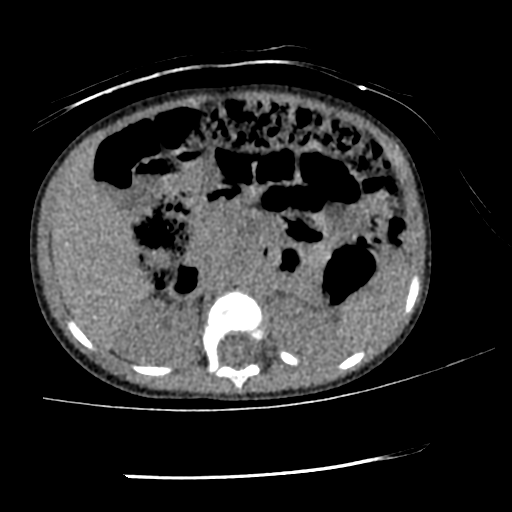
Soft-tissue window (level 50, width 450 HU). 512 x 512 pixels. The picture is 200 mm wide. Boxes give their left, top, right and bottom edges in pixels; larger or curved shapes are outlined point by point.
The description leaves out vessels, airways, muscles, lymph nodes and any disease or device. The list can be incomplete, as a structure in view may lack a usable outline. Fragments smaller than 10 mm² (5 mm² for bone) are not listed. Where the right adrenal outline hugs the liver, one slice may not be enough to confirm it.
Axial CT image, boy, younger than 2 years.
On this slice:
- Spinal canal: outline (236, 332) (248, 335) (252, 339) (255, 347) (255, 358) (252, 362) (242, 368) (234, 368) (225, 365) (219, 356) (218, 346) (221, 339) (227, 334)
- Liver: outline (90, 145) (93, 146) (91, 182) (117, 223) (144, 280) (143, 296) (106, 347) (90, 338) (68, 310) (51, 249) (52, 213) (57, 194) (75, 162)
- Spleen: outline (406, 264) (410, 267) (409, 286) (405, 305) (397, 323) (384, 336) (366, 347) (357, 349) (347, 347) (337, 330) (337, 319) (342, 307) (380, 276)
- Pancreas: outline (216, 212) (231, 215) (236, 223) (237, 230) (232, 246) (231, 260) (227, 264) (221, 264) (207, 269) (189, 259) (188, 256) (195, 239) (196, 223) (205, 214)
- Duodenum: outline (183, 262) (197, 264) (203, 269) (204, 288) (202, 293) (194, 299) (179, 300) (171, 297) (168, 294) (175, 280) (177, 265)
- Small intestine: outline (184, 105) (196, 105) (201, 113) (181, 145) (182, 151) (214, 148) (250, 154) (274, 149) (299, 153) (317, 151) (338, 160) (358, 183) (365, 215) (357, 232) (337, 244) (318, 270) (316, 294) (322, 308) (270, 287) (242, 264) (234, 256) (239, 233) (235, 216) (221, 210) (198, 214) (202, 198) (189, 185) (164, 185) (127, 218) (118, 222) (92, 177) (93, 158) (99, 140) (138, 118)
- Large intestine: outline (169, 187) (189, 188) (200, 202) (194, 218) (193, 238) (186, 256) (174, 265) (174, 275) (166, 292) (151, 295) (122, 226) (155, 194); outline (225, 96) (282, 102) (317, 110) (345, 120) (371, 135) (388, 153) (399, 177) (410, 236) (408, 258) (381, 272) (337, 311) (330, 310) (319, 294) (320, 272) (334, 250) (354, 238) (364, 224) (368, 204) (361, 184) (340, 159) (318, 149) (299, 151) (287, 146) (255, 151) (227, 146) (184, 149) (204, 114) (203, 105)
- Right kidney: outline (149, 299) (158, 299) (169, 304) (185, 302) (191, 304) (199, 314) (199, 326) (191, 347) (185, 354) (168, 363) (151, 365) (136, 363) (118, 356) (111, 348) (132, 311)
- Left kidney: outline (287, 296) (319, 309) (331, 320) (346, 352) (341, 361) (314, 361) (285, 349) (277, 343) (270, 314) (270, 303)
- Skeleton: left=68, top=322, right=92, bottom=348; left=134, top=366, right=170, bottom=376; outline (236, 291) (250, 297) (261, 312) (261, 320) (256, 327) (257, 330) (261, 331) (259, 338) (254, 337) (251, 331) (230, 330) (217, 343) (216, 353) (219, 369) (227, 366) (240, 370) (251, 364) (258, 367) (259, 371) (248, 376) (240, 387) (229, 377) (218, 376) (214, 371) (209, 370) (210, 361) (203, 341) (211, 307) (220, 297); left=281, top=351, right=297, bottom=364; left=339, top=352, right=363, bottom=369; left=406, top=277, right=418, bottom=311
- Outer skin contour: outline (250, 82) (293, 84) (340, 96) (374, 116) (403, 145) (419, 177) (429, 220) (431, 269) (423, 306) (407, 336) (382, 363) (336, 389) (271, 401) (158, 401) (131, 395) (87, 371) (60, 344) (44, 318) (30, 267) (30, 226) (38, 191) (64, 149) (107, 116) (145, 98) (174, 90)